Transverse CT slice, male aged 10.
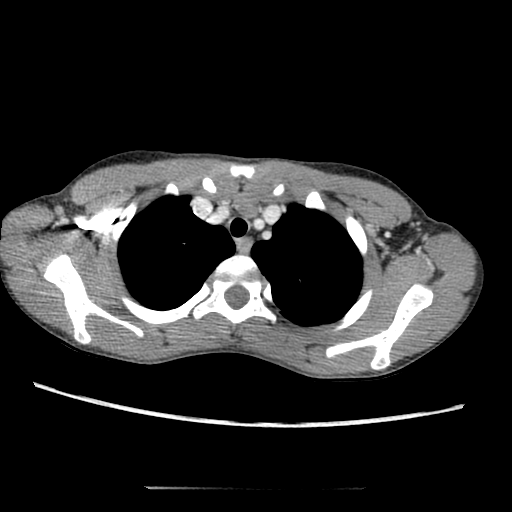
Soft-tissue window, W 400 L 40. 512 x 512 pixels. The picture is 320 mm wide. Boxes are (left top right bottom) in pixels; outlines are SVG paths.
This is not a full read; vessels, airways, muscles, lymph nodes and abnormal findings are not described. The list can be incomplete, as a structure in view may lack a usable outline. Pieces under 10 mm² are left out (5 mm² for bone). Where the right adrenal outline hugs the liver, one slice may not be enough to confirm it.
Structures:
Right lung: outline M165 196H187L192 214L210 226H222L235 249L180 305L154 309L137 299L128 288L118 259V245L134 217Z
Spinal canal: (225 284 248 308)
Esophagus: (236 237 252 252)
Left lung: outline M293 204L332 218L351 239L361 259V285L355 300L338 319L328 323L301 325L289 319L274 301L272 285L252 256V247L257 242L272 238L274 225Z
Bones: outline M61 255H66L70 259L82 281L86 295L92 303L119 320L139 328L142 331V335L139 336L120 323L90 312L85 316L84 320L85 330L90 340L86 343L79 341L74 336V327L65 306L63 292L54 283L44 277L46 268L51 261Z; outline M131 204L134 205L135 211L118 237L114 239L112 235L116 225L120 221V218L124 210Z; outline M216 280L233 282L225 289L223 295L226 303L234 310H238L249 301V291L242 282H259L261 285L259 296L262 303L275 319L253 315L235 323L216 311H210L196 318L193 313L196 307L194 306L183 317L169 322L154 324L134 314L123 300V298H126L149 310L164 312L184 304L205 284L209 292L195 305L197 306L211 296L214 290L213 283Z; (166 183 177 193); (202 177 215 192); (216 256 255 276); (230 166 254 177); (264 284 271 299); (274 184 283 195); (306 191 323 208); outline M415 284L431 291V303L420 310L409 321L391 345L389 363L387 365L376 369L372 367L371 362L376 353V347L374 345L355 347L345 352L337 353L329 357L327 356L326 351L330 347L362 340L386 330L392 323L402 298Z; outline M368 291H371V295L368 304L362 314L353 323L345 327L339 328L338 327L343 323V320L349 310Z; outline M349 217L354 219L363 230L366 239V249L364 252L360 250L348 231L346 226V220Z
Skin surface: outline M134 150L337 162L375 172L394 183L428 215L454 228L473 246L483 269L477 300L463 322L437 346L395 373L371 380L315 379L237 353H209L158 364H134L76 351L31 319L2 286L1 220L24 202L61 189L92 164L108 156Z